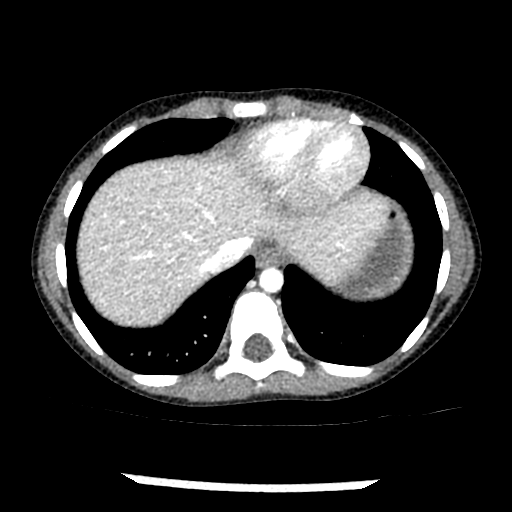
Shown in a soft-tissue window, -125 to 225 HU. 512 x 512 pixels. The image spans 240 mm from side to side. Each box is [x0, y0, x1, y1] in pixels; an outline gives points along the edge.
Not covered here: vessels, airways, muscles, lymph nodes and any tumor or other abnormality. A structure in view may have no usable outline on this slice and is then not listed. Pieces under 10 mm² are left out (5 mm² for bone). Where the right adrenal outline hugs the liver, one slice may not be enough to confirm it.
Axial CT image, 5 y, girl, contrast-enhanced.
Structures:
| Organ or tissue | Where |
|---|---|
| Vertebral canal | outline 254,334 264,336 271,344 271,350 269,354 263,359 250,359 243,352 244,342 |
| Right lung | outline 171,118 226,118 230,125 223,136 202,149 132,161 114,169 95,188 81,212 73,244 77,282 85,300 101,319 116,328 153,330 168,324 199,290 248,257 253,260 253,274 233,299 221,338 206,361 180,373 141,373 118,362 98,342 74,306 66,263 68,225 84,184 98,163 135,132 |
| Left lung | outline 366,128 392,140 421,173 441,226 441,257 429,305 404,341 375,363 346,365 319,359 301,346 282,310 282,288 284,271 290,265 333,296 356,304 389,298 407,281 415,260 412,222 406,209 395,198 364,182 371,157 |
| Heart | outline 290,117 350,124 363,133 368,145 367,167 362,177 332,205 317,213 296,215 271,207 246,179 230,153 233,141 245,130 |
| Esophagus | [257, 248, 280, 268] |
| Liver | outline 229,138 232,139 228,154 243,178 268,207 281,214 320,214 358,187 378,192 392,202 361,253 329,285 307,271 275,240 247,236 221,243 218,250 199,266 209,277 163,319 135,326 103,315 86,293 77,257 82,219 96,192 111,176 128,167 153,160 198,155 |
| Stomach | outline 390,206 397,207 403,213 411,233 411,260 404,280 388,295 375,299 359,300 338,293 333,289 334,282 365,250 |
| Bone | [55, 244, 66, 286]; [64, 181, 81, 216]; outline 74,313 78,316 87,328 102,351 101,354 94,351 80,335 73,320; outline 132,126 134,129 128,135 109,150 105,152 103,151 103,147 115,135 125,128; [134, 375, 177, 386]; outline 250,292 263,293 275,304 281,321 281,340 288,355 303,366 301,375 287,370 276,370 258,380 239,372 230,372 219,378 216,377 216,370 230,356 229,349 232,343 230,330 234,308 239,298 with a hole 255,332 266,336 275,350 267,359 255,363 241,355 243,343; [233, 103, 265, 116]; outline 321,362 344,366 364,367 369,368 371,370 364,376 336,376 327,372 320,363; [349, 114, 362, 124]; [400, 142, 424, 168]; [402, 318, 427, 351]; [434, 192, 449, 229]; [437, 250, 450, 291] |
| Body surface (skin) | outline 275,88 317,88 358,96 392,113 426,140 456,179 473,216 481,252 473,291 454,322 423,354 387,380 349,397 325,401 279,400 188,407 139,394 109,378 77,354 46,312 32,276 32,244 43,207 59,177 83,146 136,106 187,92 |